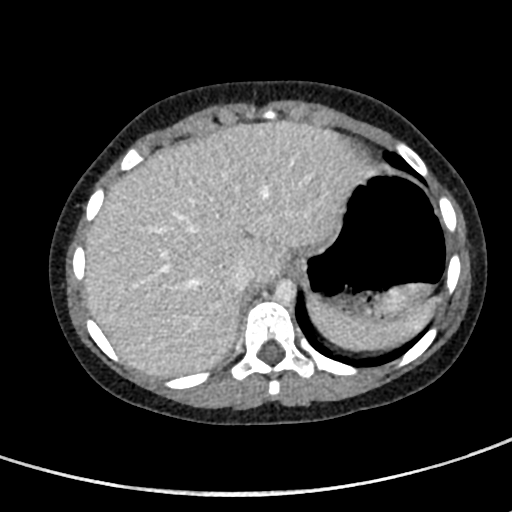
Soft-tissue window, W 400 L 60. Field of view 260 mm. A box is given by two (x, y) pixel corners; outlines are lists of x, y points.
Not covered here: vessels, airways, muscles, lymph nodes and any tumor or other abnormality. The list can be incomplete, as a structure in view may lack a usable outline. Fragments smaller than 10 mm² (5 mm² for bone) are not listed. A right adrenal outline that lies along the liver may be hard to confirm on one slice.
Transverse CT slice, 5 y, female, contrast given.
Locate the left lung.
Outline (379, 177) (389, 178) (391, 180) (404, 180) (412, 185) (383, 184) (373, 187) (366, 191) (357, 200) (353, 206) (350, 215) (347, 215) (348, 209) (350, 207) (350, 201) (354, 193) (361, 186) (367, 188) (368, 183) (373, 178); (387, 154)-(409, 170).
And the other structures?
Liver: outline (270, 121) (312, 124) (344, 134) (367, 147) (373, 153) (375, 163) (347, 190) (337, 225) (329, 237) (298, 247) (293, 251) (289, 265) (277, 278) (263, 285) (251, 286) (244, 292) (239, 305) (235, 344) (223, 361) (204, 371) (170, 378) (138, 371) (117, 354) (91, 315) (85, 297) (86, 243) (106, 195) (135, 167) (172, 144) (230, 126)
Vertebral canal: (259, 339)-(285, 365)
Stomach: outline (379, 165) (407, 174) (427, 189) (439, 210) (447, 243) (447, 264) (437, 288) (403, 315) (385, 321) (358, 317) (307, 291) (297, 265) (301, 252) (323, 244) (335, 235) (350, 190) (368, 171)
Spleen: outline (308, 295) (318, 298) (344, 314) (375, 323) (397, 320) (430, 298) (436, 296) (439, 299) (428, 320) (408, 338) (381, 351) (360, 352) (340, 347) (320, 332) (308, 311) (306, 304)
Bone: (74, 249)-(84, 277); (86, 192)-(103, 217); outline (90, 322) (94, 323) (99, 328) (109, 343) (114, 352) (113, 357) (105, 353) (91, 336) (88, 330) (88, 324); (122, 151)-(139, 168); (170, 374)-(205, 387); outline (265, 302) (278, 304) (286, 310) (293, 328) (293, 343) (305, 360) (312, 359) (310, 352) (303, 346) (305, 342) (319, 354) (349, 366) (352, 372) (340, 375) (315, 368) (310, 375) (303, 376) (292, 369) (277, 369) (285, 356) (285, 350) (271, 335) (257, 350) (257, 357) (269, 369) (265, 372) (252, 372) (240, 379) (235, 377) (232, 371) (246, 353) (248, 316) (253, 308); (270, 382)-(279, 393); (399, 146)-(425, 172); outline (429, 332) (433, 332) (434, 335) (428, 346) (414, 359) (408, 362) (404, 362) (403, 358) (405, 354); (440, 200)-(455, 227); (448, 258)-(459, 288)
Body surface (skin): outline (251, 80) (307, 80) (367, 94) (414, 125) (466, 185) (477, 209) (485, 240) (485, 294) (477, 321) (458, 357) (441, 376) (419, 391) (379, 407) (322, 421) (276, 425) (199, 423) (149, 411) (111, 394) (88, 374) (68, 344) (54, 311) (48, 267) (58, 218) (77, 181) (110, 141) (152, 104) (200, 86)